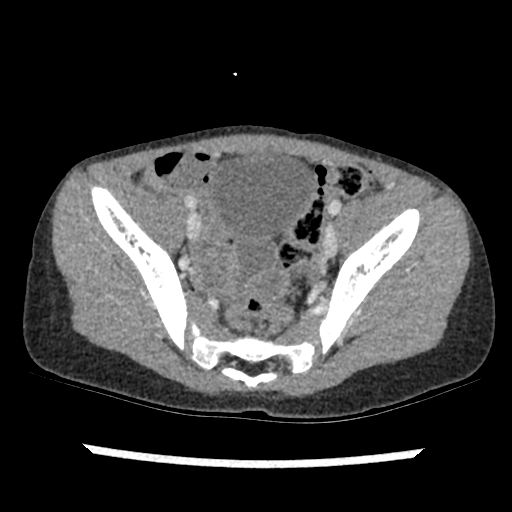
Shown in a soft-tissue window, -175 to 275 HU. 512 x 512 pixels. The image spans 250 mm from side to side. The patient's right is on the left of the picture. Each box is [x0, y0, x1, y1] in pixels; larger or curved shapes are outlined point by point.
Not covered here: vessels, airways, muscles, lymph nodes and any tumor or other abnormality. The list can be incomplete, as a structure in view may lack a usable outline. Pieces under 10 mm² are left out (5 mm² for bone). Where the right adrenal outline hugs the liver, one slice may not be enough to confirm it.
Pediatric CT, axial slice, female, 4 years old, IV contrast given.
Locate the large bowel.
At [140, 164, 161, 190]; outline 250,297 279,303 293,309 294,316 292,321 284,330 275,335 258,335 231,329 227,326 225,321 224,312 226,308 239,300; outline 319,161 366,166 375,175 377,185 357,197 335,197 328,202 323,220 318,271 311,283 301,287 289,277 280,263 277,251 284,237 304,215 314,198 317,181 313,167; area 17.1 cm².
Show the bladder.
Outline 260,154 298,160 309,168 314,189 303,213 287,229 266,238 246,239 229,233 220,225 210,194 210,176 216,164 224,159; area 17.3 cm².
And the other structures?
Small bowel: outline 176,149 221,154 208,177 209,200 215,219 223,231 235,238 246,241 272,239 276,242 276,259 293,286 286,299 250,295 224,307 217,298 194,288 195,270 187,241 202,233 198,201 191,194 175,194 168,190 150,165 156,156; area 20.8 cm²
Bone: outline 93,187 106,189 140,229 169,256 186,304 182,349 167,332 139,270 101,224 92,201; outline 192,324 196,326 201,336 210,341 233,342 238,339 252,338 284,346 298,345 304,342 310,343 314,348 311,365 305,371 295,373 292,370 292,360 287,354 276,353 254,361 225,350 218,354 217,362 212,367 209,369 205,368 192,358 194,354 192,345 195,338 192,333; outline 225,368 232,368 250,377 255,377 260,374 268,373 275,374 276,376 274,379 268,382 261,381 255,386 248,386 244,381 240,379 235,380 224,374 222,371; outline 408,209 416,209 419,214 417,230 410,246 373,285 347,318 339,337 323,353 319,327 328,312 326,308 329,306 343,263 383,227
Body surface (skin): outline 234,125 275,127 350,142 417,166 439,178 458,195 479,231 494,296 492,342 483,362 473,373 450,385 386,407 342,417 290,419 259,413 211,413 165,407 62,378 37,364 26,347 23,334 26,278 38,221 63,177 81,161 103,152